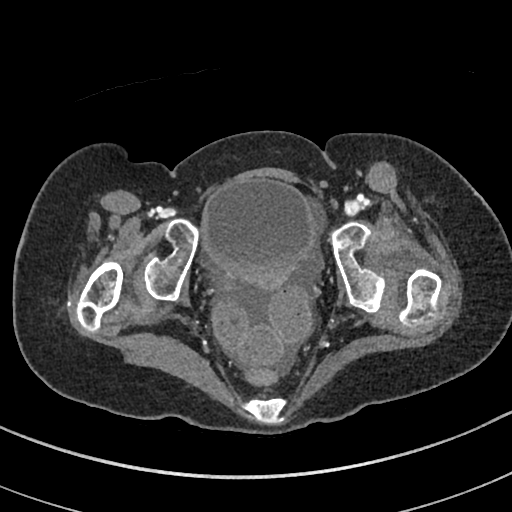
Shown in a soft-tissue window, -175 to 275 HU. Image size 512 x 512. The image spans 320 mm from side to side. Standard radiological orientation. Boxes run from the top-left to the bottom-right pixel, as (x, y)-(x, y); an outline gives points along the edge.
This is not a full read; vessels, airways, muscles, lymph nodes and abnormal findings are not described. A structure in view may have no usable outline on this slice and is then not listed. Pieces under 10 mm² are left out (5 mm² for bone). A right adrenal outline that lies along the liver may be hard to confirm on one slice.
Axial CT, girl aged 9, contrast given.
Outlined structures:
[{"structure": "large intestine", "location": ["outline (287, 285) (300, 286) (307, 293) (312, 314) (312, 326) (307, 339) (302, 343) (287, 345) (283, 358) (277, 363) (264, 366) (242, 364) (216, 339) (211, 320) (212, 309) (220, 300) (232, 299) (241, 304) (251, 326) (264, 326) (269, 321) (268, 306) (271, 299)", "(222, 275)-(237, 290)"]},
{"structure": "urinary bladder", "location": ["outline (247, 178) (266, 178) (295, 187) (304, 197) (314, 224) (310, 246) (294, 263) (273, 275) (253, 279) (237, 277) (220, 267) (206, 251) (201, 238) (202, 210) (209, 197) (222, 186)"]},
{"structure": "rectum", "location": ["(244, 368)-(277, 386)"]},
{"structure": "uterus and cervix", "location": ["outline (289, 268) (293, 269) (291, 274) (286, 281) (277, 289) (261, 289) (250, 282) (252, 280) (259, 280) (275, 276)"]},
{"structure": "right proximal femur", "location": ["(76, 261)-(122, 330)"]},
{"structure": "left femoral head", "location": ["(398, 269)-(442, 327)"]},
{"structure": "other bones", "location": ["outline (173, 220) (189, 222) (197, 230) (197, 243) (177, 298) (161, 299) (154, 297) (148, 291) (144, 277) (146, 266) (153, 258) (165, 259) (171, 252) (171, 246) (163, 233)", "(245, 398)-(285, 421)", "outline (349, 223) (361, 224) (370, 231) (363, 244) (356, 247) (353, 251) (353, 259) (362, 270) (375, 272) (383, 279) (383, 291) (379, 307) (375, 311) (367, 311) (350, 302) (346, 284) (334, 254) (332, 234)"]},
{"structure": "skin surface", "location": ["outline (258, 130) (289, 132) (316, 143) (352, 132) (387, 132) (414, 140) (443, 158) (488, 204) (510, 237) (510, 330) (477, 366) (439, 387) (404, 399) (372, 405) (339, 421) (312, 425) (276, 437) (216, 433) (176, 419) (123, 417) (76, 403) (54, 392) (24, 359) (12, 319) (16, 250) (30, 208) (47, 177) (66, 157) (90, 144) (114, 144) (136, 160) (172, 166) (216, 140)"]}]